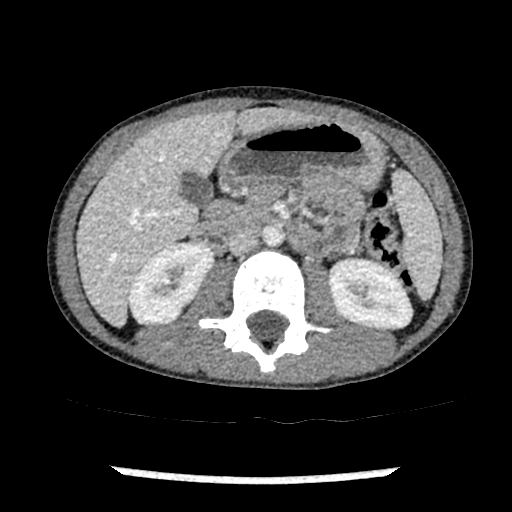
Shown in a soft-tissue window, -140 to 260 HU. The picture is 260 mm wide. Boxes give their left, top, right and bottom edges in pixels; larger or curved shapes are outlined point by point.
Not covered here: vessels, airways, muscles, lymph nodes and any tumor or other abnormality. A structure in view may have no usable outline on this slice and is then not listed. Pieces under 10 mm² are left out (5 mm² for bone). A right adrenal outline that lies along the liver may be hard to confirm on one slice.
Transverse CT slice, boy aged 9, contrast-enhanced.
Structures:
- Liver: outline (268, 107) (330, 118) (277, 125) (252, 133) (239, 131) (222, 150) (209, 173) (190, 166) (183, 167) (177, 175) (177, 188) (182, 199) (195, 208) (195, 221) (183, 237) (157, 249) (136, 271) (127, 293) (125, 323) (117, 327) (102, 318) (90, 303) (82, 284) (77, 230) (88, 200) (110, 167) (140, 138) (164, 123) (200, 114)
- Gallbladder: left=179, top=168, right=212, bottom=206
- Spleen: outline (398, 169) (409, 173) (423, 188) (433, 206) (441, 231) (442, 256) (439, 276) (432, 296) (425, 301) (418, 294) (403, 256) (402, 226) (392, 191) (392, 175)
- Stomach: outline (330, 121) (361, 127) (381, 143) (385, 168) (374, 188) (366, 190) (347, 179) (319, 170) (308, 170) (295, 181) (242, 179) (232, 177) (224, 170) (224, 161) (230, 150) (250, 136) (282, 127)
- Pancreas: outline (241, 205) (253, 206) (264, 211) (250, 217) (241, 223) (235, 224) (225, 223) (221, 221) (230, 211)
- Duodenum: outline (261, 214) (272, 214) (283, 220) (296, 222) (302, 225) (306, 234) (303, 250) (300, 252) (293, 247) (286, 232) (280, 225) (269, 222) (262, 224) (256, 233) (240, 232) (231, 235) (225, 251) (221, 254) (216, 253) (205, 243) (190, 236) (190, 230) (198, 224) (219, 223) (226, 225) (241, 225)
- Small intestine: left=202, top=198, right=235, bottom=217; left=245, top=181, right=287, bottom=208; outline (310, 172) (335, 176) (351, 184) (360, 192) (365, 205) (365, 215) (358, 226) (359, 234) (351, 249) (335, 251) (324, 256) (310, 255) (305, 252) (308, 231) (322, 228) (330, 215) (324, 205) (309, 201) (302, 192) (302, 181)
- Large intestine: outline (379, 187) (384, 188) (389, 195) (389, 219) (397, 233) (395, 240) (399, 244) (403, 262) (413, 283) (413, 287) (409, 291) (392, 271) (369, 255) (364, 247) (364, 231) (370, 215) (369, 198) (371, 193)
- Right kidney: outline (181, 242) (197, 242) (208, 247) (213, 253) (210, 270) (195, 295) (173, 321) (162, 325) (139, 323) (129, 307) (130, 289) (135, 276) (155, 253)
- Left kidney: outline (356, 257) (380, 264) (398, 279) (413, 309) (413, 316) (406, 326) (397, 329) (377, 329) (355, 323) (339, 314) (329, 286) (329, 272) (336, 262)
- Bones: outline (263, 251) (287, 256) (296, 264) (303, 279) (305, 321) (316, 328) (329, 330) (309, 329) (305, 333) (307, 349) (299, 354) (285, 353) (276, 358) (273, 363) (275, 368) (267, 372) (260, 369) (251, 354) (233, 352) (227, 348) (224, 345) (226, 333) (222, 329) (203, 328) (199, 324) (201, 319) (224, 319) (231, 315) (237, 271) (246, 260) with a hole (264, 308) (282, 313) (290, 323) (284, 332) (284, 340) (269, 355) (249, 338) (245, 321) (252, 312)
- Skin surface: outline (232, 86) (287, 87) (363, 104) (414, 131) (448, 170) (463, 200) (471, 229) (469, 289) (463, 306) (448, 328) (406, 364) (379, 377) (322, 389) (269, 389) (200, 383) (146, 371) (105, 354) (82, 337) (60, 310) (48, 275) (48, 234) (60, 193) (83, 156) (103, 134) (134, 114) (191, 93)